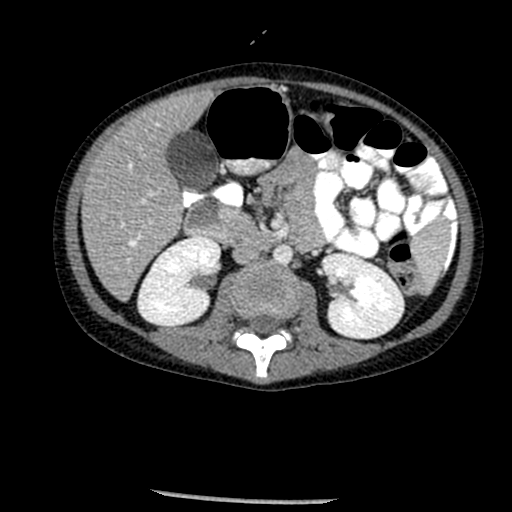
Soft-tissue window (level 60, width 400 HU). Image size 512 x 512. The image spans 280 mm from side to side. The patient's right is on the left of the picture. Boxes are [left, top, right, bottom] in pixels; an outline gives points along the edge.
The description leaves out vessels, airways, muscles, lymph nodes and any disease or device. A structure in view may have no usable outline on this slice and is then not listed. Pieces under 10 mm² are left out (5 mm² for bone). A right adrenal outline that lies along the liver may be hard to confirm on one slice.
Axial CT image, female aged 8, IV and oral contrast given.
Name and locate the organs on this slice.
- Liver: outline 213,89 218,91 196,119 185,130 172,136 163,150 179,186 181,227 147,261 127,300 122,301 97,274 84,242 82,193 90,166 106,139 138,111 166,98; about 44.1 cm² on this slice
- Gallbladder: [166, 129, 217, 188]; about 6.9 cm² on this slice
- Spleen: [410, 216, 449, 286]; about 5.8 cm² on this slice
- Stomach: outline 260,85 276,89 287,102 291,115 289,141 285,153 271,168 254,175 238,175 220,159 206,129 206,116 220,92; about 18.6 cm² on this slice
- Pancreas: [213, 207, 265, 246]; about 4.1 cm² on this slice
- Duodenum: [186, 199, 220, 231]; about 2.7 cm² on this slice
- Small intestine: outline 326,99 362,104 381,112 403,125 432,153 449,184 456,215 456,242 449,265 452,226 444,213 437,214 416,232 399,228 369,258 331,246 312,250 296,247 284,210 275,201 268,200 262,178 280,164 290,148 296,114 310,103; about 62.2 cm² on this slice
- Large intestine: outline 227,181 235,181 240,185 242,192 242,201 240,204 231,205 222,201 214,195 209,195 198,199 187,207 184,205 184,194 186,192 200,192 212,186; outline 399,234 406,234 409,238 408,248 421,289 421,292 418,295 410,296 406,294 391,274 384,258 384,250 386,246; about 6.8 cm² on this slice
- Right kidney: outline 193,237 212,240 220,249 216,283 208,290 210,301 207,309 194,320 181,325 160,325 146,320 138,310 137,296 148,270 165,249 180,240; about 16.6 cm² on this slice
- Left kidney: outline 335,252 344,252 370,262 393,280 402,293 404,306 392,328 372,338 351,338 341,335 331,327 327,311 334,296 322,268 322,260; about 15.9 cm² on this slice
- Skeleton: outline 282,332 288,334 290,337 288,340 287,339 285,341 286,345 281,349 276,349 272,353 265,370 266,375 264,377 257,375 255,358 253,354 248,349 240,347 237,344 237,339 234,336 236,333 240,335 244,333 252,333 262,341 276,334 282,336
- Outer skin contour: outline 247,62 311,66 359,80 420,117 446,142 461,163 481,213 481,274 477,291 462,322 447,341 426,358 394,371 355,381 260,391 136,363 97,343 72,316 56,275 52,234 60,182 78,147 102,120 130,100 197,72